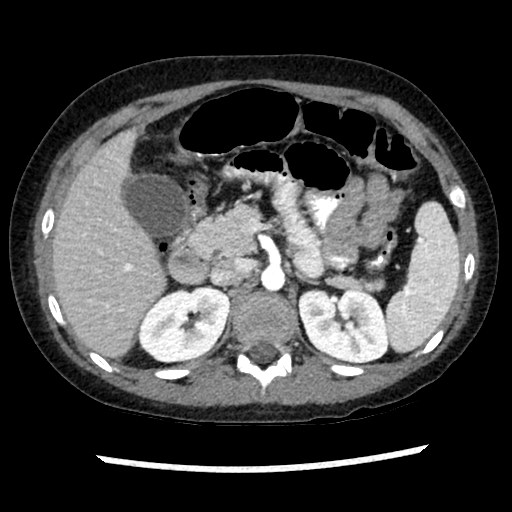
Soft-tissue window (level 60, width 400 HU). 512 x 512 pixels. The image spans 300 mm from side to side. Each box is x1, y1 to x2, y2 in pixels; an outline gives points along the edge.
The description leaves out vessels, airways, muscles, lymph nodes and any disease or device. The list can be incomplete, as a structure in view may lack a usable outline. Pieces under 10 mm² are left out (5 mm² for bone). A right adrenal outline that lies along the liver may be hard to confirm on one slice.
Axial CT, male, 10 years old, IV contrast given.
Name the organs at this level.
Spinal canal, liver, gallbladder, spleen, pancreas, duodenum, small intestine, large intestine, left adrenal gland, right kidney and left kidney.
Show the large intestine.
Outline [192, 169, 203, 172, 211, 182, 211, 188, 206, 200, 207, 213, 201, 217, 189, 233, 169, 251, 165, 262, 168, 273, 166, 274, 155, 243, 157, 240, 168, 238, 177, 234, 187, 226, 190, 212, 183, 181, 186, 172]; outline [246, 85, 278, 88, 368, 112, 390, 133, 398, 132, 406, 138, 419, 156, 422, 167, 410, 178, 395, 182, 385, 171, 357, 166, 329, 139, 308, 133, 296, 133, 275, 144, 243, 147, 207, 157, 189, 167, 175, 165, 166, 158, 174, 144, 172, 128, 186, 112, 213, 94]; outline [389, 225, 394, 225, 398, 230, 397, 247, 394, 250, 387, 267, 382, 272, 376, 275, 370, 274, 366, 271, 361, 261, 364, 258, 373, 258, 378, 254, 384, 238, 386, 228]; 52.3 cm².
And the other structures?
Spinal canal: x1=248 y1=340 x2=277 y2=363
Liver: outline [127, 128, 133, 128, 137, 137, 129, 167, 119, 183, 119, 203, 150, 239, 167, 285, 143, 313, 131, 348, 119, 358, 110, 358, 89, 349, 70, 325, 56, 287, 52, 250, 64, 201, 76, 176, 103, 143]; 54.8 cm²
Gallbladder: outline [138, 174, 165, 176, 181, 188, 188, 210, 187, 221, 181, 229, 164, 237, 152, 237, 128, 213, 121, 200, 121, 185, 127, 178]; 11.5 cm²
Spleen: outline [427, 200, 441, 204, 453, 230, 459, 250, 458, 283, 451, 305, 430, 335, 414, 349, 398, 353, 388, 339, 386, 308, 408, 274, 413, 246, 419, 237, 414, 219]; 23.9 cm²
Pancreas: outline [240, 203, 255, 204, 263, 212, 264, 218, 257, 225, 254, 233, 257, 251, 252, 254, 226, 257, 206, 255, 190, 239, 192, 231, 203, 218, 221, 214]; x1=323 y1=274 x2=386 y2=291; 12.6 cm²
Duodenum: x1=168 y1=239 x2=210 y2=285; 5.0 cm²
Small intestine: outline [297, 139, 325, 142, 345, 158, 355, 174, 364, 176, 378, 171, 387, 176, 391, 188, 398, 186, 407, 190, 397, 220, 385, 226, 375, 251, 360, 249, 359, 261, 353, 271, 327, 270, 319, 279, 304, 276, 286, 254, 282, 225, 271, 201, 270, 190, 249, 181, 226, 183, 220, 178, 220, 168, 236, 153, 252, 148, 281, 152, 289, 142]; 49.5 cm²
Left adrenal gland: outline [294, 271, 297, 271, 306, 279, 320, 282, 318, 284, 312, 284, 303, 281, 295, 275, 293, 272]
Right kidney: outline [198, 287, 214, 288, 227, 296, 229, 308, 223, 331, 213, 346, 201, 355, 174, 362, 156, 359, 139, 342, 142, 320, 149, 309, 166, 294, 177, 289, 191, 292]; 18.0 cm²
Left kidney: outline [310, 289, 324, 291, 335, 304, 334, 319, 340, 324, 342, 331, 348, 320, 338, 310, 341, 295, 354, 290, 372, 296, 384, 319, 387, 339, 384, 354, 372, 361, 353, 363, 332, 357, 314, 346, 306, 334, 298, 307, 299, 296]; 17.4 cm²
Bones: x1=42 y1=210 x2=54 y2=233; x1=48 y1=296 x2=63 y2=323; x1=90 y1=353 x2=112 y2=371; x1=156 y1=369 x2=188 y2=379; outline [286, 353, 290, 357, 291, 370, 289, 372, 287, 370, 284, 376, 275, 376, 265, 386, 263, 386, 261, 382, 250, 373, 241, 371, 237, 365, 238, 357, 240, 355, 243, 355, 249, 360, 249, 362, 252, 365, 255, 365, 262, 371, 264, 371, 270, 366, 276, 365, 278, 360]; x1=332 y1=365 x2=362 y2=375; x1=423 y1=331 x2=442 y2=352; x1=450 y1=187 x2=464 y2=207; x1=464 y1=254 x2=474 y2=279
Skin surface: outline [217, 54, 320, 54, 360, 60, 389, 70, 411, 82, 435, 104, 477, 162, 491, 192, 499, 237, 497, 276, 491, 302, 480, 328, 467, 347, 439, 377, 416, 393, 395, 403, 344, 417, 294, 425, 183, 423, 125, 413, 96, 401, 70, 383, 32, 339, 14, 295, 8, 233, 18, 184, 38, 144, 58, 116, 81, 93, 110, 74, 153, 60]